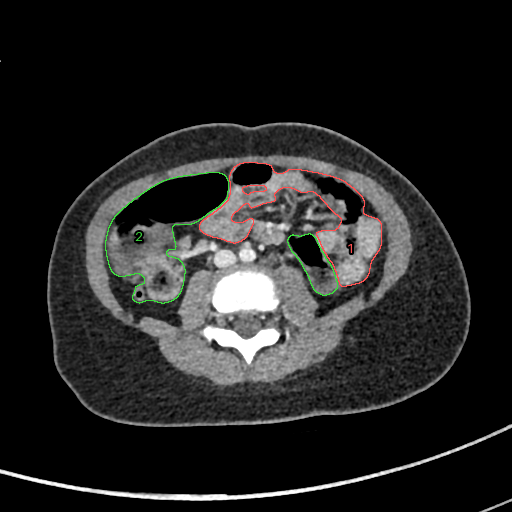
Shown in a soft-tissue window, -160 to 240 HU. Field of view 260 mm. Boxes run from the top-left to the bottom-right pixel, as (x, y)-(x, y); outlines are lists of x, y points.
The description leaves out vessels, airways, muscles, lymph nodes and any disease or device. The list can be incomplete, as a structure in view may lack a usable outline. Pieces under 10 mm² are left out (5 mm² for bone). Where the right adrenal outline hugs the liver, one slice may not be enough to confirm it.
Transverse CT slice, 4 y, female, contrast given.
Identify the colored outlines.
1: small intestine
2: large intestine
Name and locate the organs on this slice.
Small intestine: outline (243, 162) (266, 163) (277, 173) (288, 169) (318, 172) (339, 178) (353, 187) (364, 200) (363, 212) (381, 223) (381, 245) (371, 261) (367, 277) (359, 283) (339, 284) (316, 232) (334, 230) (341, 219) (312, 191) (300, 192) (283, 187) (274, 194) (274, 201) (251, 208) (244, 204) (231, 217) (235, 222) (253, 219) (247, 236) (241, 241) (233, 243) (203, 233) (199, 229) (200, 222) (228, 199) (230, 172) with a hole (248, 185) (263, 185) (266, 189) (247, 194) (242, 188)
Large intestine: outline (206, 172) (219, 172) (226, 176) (227, 197) (198, 221) (172, 227) (176, 246) (166, 253) (178, 258) (184, 266) (180, 293) (164, 303) (134, 301) (135, 286) (143, 283) (144, 278) (138, 273) (118, 276) (111, 271) (105, 240) (112, 219) (155, 184) (177, 176); outline (308, 233) (312, 234) (316, 238) (321, 250) (333, 269) (337, 281) (337, 288) (332, 293) (322, 295) (313, 289) (301, 263) (288, 245) (287, 239) (290, 235) (293, 234) (300, 236)
Bones: outline (207, 327) (231, 330) (243, 339) (249, 339) (253, 337) (260, 330) (272, 328) (279, 335) (274, 343) (260, 347) (253, 355) (251, 361) (248, 363) (237, 348) (233, 346) (220, 345) (213, 337) (208, 339) (204, 334) (204, 330); (212, 271)-(278, 312)
Skin surface: outline (274, 122) (313, 124) (358, 142) (399, 171) (428, 201) (455, 245) (469, 288) (469, 327) (456, 360) (437, 382) (419, 394) (395, 405) (362, 413) (271, 425) (223, 427) (138, 427) (95, 414) (65, 383) (56, 367) (52, 350) (47, 309) (48, 267) (58, 227) (68, 208) (101, 173) (160, 136) (206, 123) (256, 125)